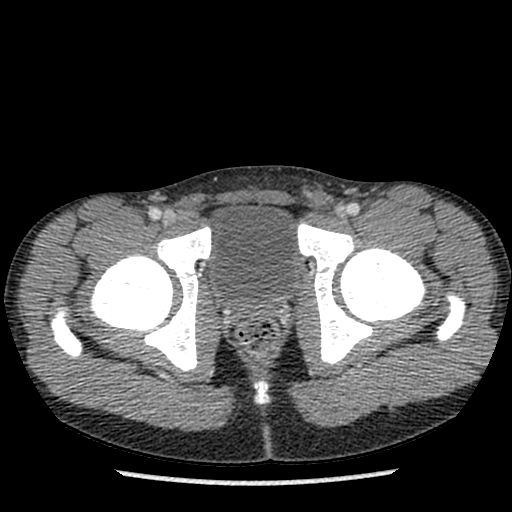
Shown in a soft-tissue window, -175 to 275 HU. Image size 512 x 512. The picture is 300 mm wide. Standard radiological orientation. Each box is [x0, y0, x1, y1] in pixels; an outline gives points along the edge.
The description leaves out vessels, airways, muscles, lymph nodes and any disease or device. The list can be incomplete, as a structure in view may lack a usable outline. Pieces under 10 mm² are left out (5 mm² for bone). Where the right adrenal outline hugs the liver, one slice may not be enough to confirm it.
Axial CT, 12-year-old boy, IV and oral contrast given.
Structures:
Urinary bladder: outline 237,206 285,210 291,217 299,269 298,285 292,297 275,301 231,302 211,295 213,216 220,208. The rectum is at [234, 317, 280, 364]. The right femoral head is at outline 58,315 64,316 62,321 80,343 81,351 79,354 71,354 64,350 57,343 54,337 52,325; outline 137,256 159,264 172,286 172,300 166,316 157,325 145,329 129,329 108,323 94,311 92,303 94,289 101,277 121,260. Left proximal femur: outline 370,248 382,248 394,253 420,276 423,295 407,313 392,319 370,321 353,314 344,301 341,290 344,267 355,255; outline 452,298 457,298 463,302 463,317 460,325 446,339 441,340 437,336 437,331 452,311. The other bones are at outline 205,227 209,229 209,254 205,258 198,258 193,264 197,275 195,305 197,362 192,369 183,370 144,340 151,328 164,326 172,319 183,297 182,286 175,271 158,256 158,245 163,240; [256, 382, 267, 402]; outline 302,224 346,234 353,242 351,252 334,270 331,292 336,304 348,317 371,327 372,332 334,363 323,360 321,356 320,316 314,288 317,264 313,256 305,255 300,250 298,228. Skin surface: outline 271,164 310,168 351,180 429,184 465,199 490,222 510,256 510,298 487,364 459,410 438,429 402,445 363,457 315,465 268,463 250,467 206,467 173,463 104,445 69,428 55,414 30,376 4,305 2,292 8,270 27,232 49,212 84,196 149,190 221,168.